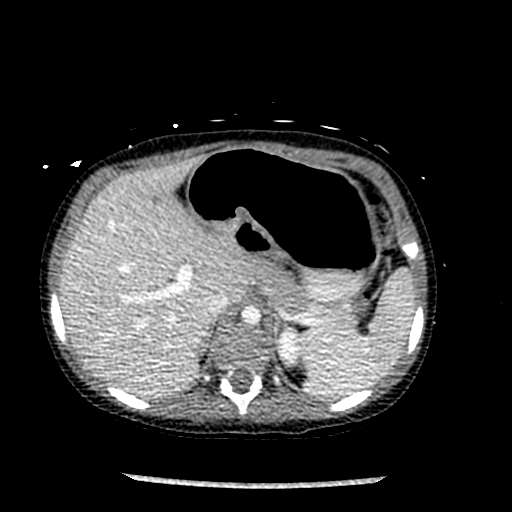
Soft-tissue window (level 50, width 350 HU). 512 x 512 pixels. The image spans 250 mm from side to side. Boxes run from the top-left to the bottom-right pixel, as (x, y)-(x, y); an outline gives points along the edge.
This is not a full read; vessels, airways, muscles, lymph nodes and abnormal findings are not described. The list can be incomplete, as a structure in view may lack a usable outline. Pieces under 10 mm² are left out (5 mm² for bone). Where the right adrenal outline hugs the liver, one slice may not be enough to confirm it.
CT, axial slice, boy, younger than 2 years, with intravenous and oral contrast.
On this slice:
Liver: outline (200, 154) (203, 155) (172, 192) (191, 219) (253, 266) (255, 277) (251, 287) (235, 288) (222, 313) (211, 319) (198, 347) (198, 373) (194, 383) (169, 397) (141, 397) (92, 374) (76, 356) (66, 333) (60, 306) (61, 263) (87, 205) (110, 182) (128, 172) (172, 164). Stomach: outline (238, 145) (253, 145) (329, 166) (345, 172) (358, 184) (373, 215) (380, 259) (373, 276) (353, 298) (329, 304) (311, 298) (271, 238) (247, 218) (240, 217) (217, 231) (201, 223) (190, 211) (184, 192) (191, 171) (211, 152). The right adrenal gland is at outline (214, 319) (217, 320) (211, 338) (202, 358) (199, 360) (201, 346). Small intestine: outline (240, 219) (251, 222) (270, 239) (281, 256) (285, 264) (284, 266) (258, 267) (233, 249) (224, 240) (224, 229). Spinal canal at (228, 364)-(253, 391). The pancreas is at outline (265, 268) (287, 271) (295, 279) (306, 298) (316, 305) (342, 306) (349, 304) (356, 314) (355, 322) (340, 326) (318, 326) (287, 318) (268, 301) (258, 287) (257, 273). The left adrenal gland is at (272, 313)-(286, 343). Left kidney: (278, 327)-(298, 371). Spleen at outline (400, 266) (407, 267) (411, 273) (414, 309) (407, 339) (392, 367) (369, 388) (333, 400) (309, 396) (303, 389) (304, 372) (298, 350) (300, 334) (311, 328) (329, 328) (354, 329) (366, 335) (384, 285). The large intestine is at outline (369, 192) (377, 193) (383, 198) (391, 217) (397, 251) (392, 259) (393, 268) (383, 283) (375, 302) (367, 315) (363, 319) (360, 319) (352, 301) (373, 280) (382, 262) (380, 233) (376, 217) (367, 196). The bones are at (51, 295)-(65, 340); (108, 387)-(148, 408); outline (255, 376) (259, 377) (261, 387) (258, 392) (247, 403) (245, 412) (241, 413) (237, 404) (222, 392) (222, 389) (220, 387) (222, 380) (224, 378) (226, 379) (231, 386) (231, 390) (234, 393) (241, 395) (247, 393) (250, 390) (250, 386) (254, 381); (331, 390)-(370, 410); (403, 242)-(417, 257); (408, 308)-(423, 352). Skin surface: outline (219, 128) (296, 128) (340, 136) (380, 155) (411, 190) (435, 259) (435, 316) (427, 351) (413, 381) (393, 405) (378, 415) (301, 435) (194, 436) (170, 433) (126, 421) (97, 408) (77, 392) (58, 365) (46, 336) (40, 309) (40, 261) (52, 219) (70, 187) (90, 165) (139, 140) (175, 131).